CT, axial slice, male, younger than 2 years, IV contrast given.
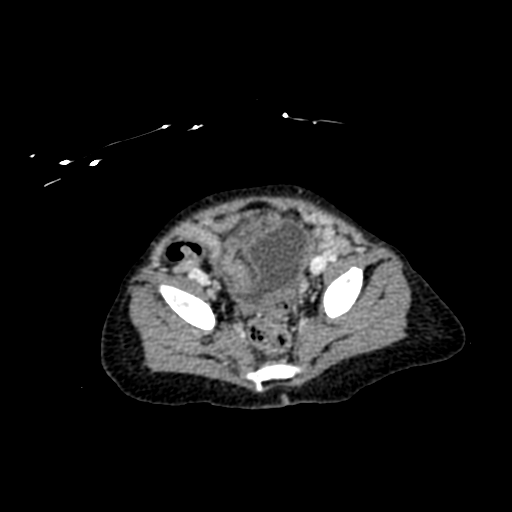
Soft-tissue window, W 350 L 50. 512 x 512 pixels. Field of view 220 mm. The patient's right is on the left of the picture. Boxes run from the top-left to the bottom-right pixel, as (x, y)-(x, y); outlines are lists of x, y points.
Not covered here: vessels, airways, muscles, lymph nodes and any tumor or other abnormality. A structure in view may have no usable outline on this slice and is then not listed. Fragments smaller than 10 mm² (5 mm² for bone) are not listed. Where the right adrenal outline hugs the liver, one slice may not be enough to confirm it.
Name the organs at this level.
Small intestine, large intestine, urinary bladder and rectum.
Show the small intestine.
Outline (258, 208) (272, 210) (281, 218) (254, 234) (243, 245) (241, 253) (257, 288) (251, 292) (236, 292) (234, 295) (244, 302) (260, 305) (256, 313) (243, 317) (239, 306) (229, 296) (226, 282) (213, 272) (207, 258) (170, 263) (163, 258) (163, 251) (176, 234) (198, 220) (216, 219).
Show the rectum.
At (246, 318)-(292, 357).
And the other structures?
Large intestine: (260, 281)-(297, 323)
Urinary bladder: outline (284, 219) (294, 222) (313, 238) (315, 250) (310, 262) (285, 287) (265, 294) (262, 303) (253, 303) (238, 297) (237, 294) (250, 294) (258, 290) (258, 283) (244, 254) (247, 242)
Bones: outline (163, 285) (171, 286) (191, 294) (207, 304) (214, 316) (214, 324) (212, 328) (209, 330) (205, 330) (191, 324) (182, 318) (170, 306) (162, 295) (160, 288); outline (280, 364) (295, 367) (298, 370) (289, 377) (270, 377) (268, 379) (263, 379) (259, 383) (261, 387) (260, 389) (257, 388) (256, 382) (247, 376) (248, 374) (254, 373) (266, 366); (323, 267)-(362, 318)
Skin surface: outline (264, 184) (294, 184) (315, 191) (396, 248) (456, 316) (462, 329) (459, 348) (443, 360) (398, 372) (346, 399) (329, 403) (268, 410) (208, 404) (164, 405) (136, 399) (120, 389) (103, 367) (100, 343) (107, 314) (126, 273) (164, 224) (188, 204) (215, 192)